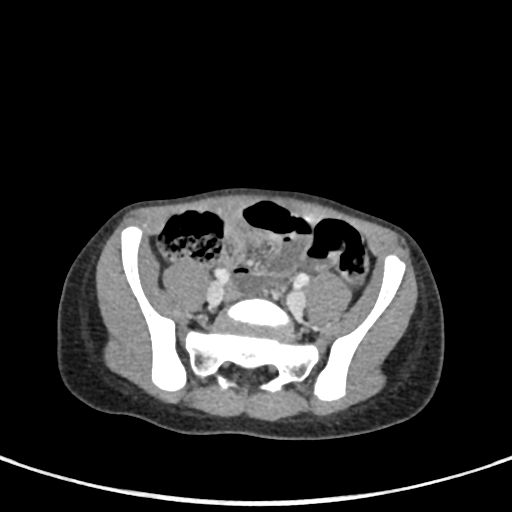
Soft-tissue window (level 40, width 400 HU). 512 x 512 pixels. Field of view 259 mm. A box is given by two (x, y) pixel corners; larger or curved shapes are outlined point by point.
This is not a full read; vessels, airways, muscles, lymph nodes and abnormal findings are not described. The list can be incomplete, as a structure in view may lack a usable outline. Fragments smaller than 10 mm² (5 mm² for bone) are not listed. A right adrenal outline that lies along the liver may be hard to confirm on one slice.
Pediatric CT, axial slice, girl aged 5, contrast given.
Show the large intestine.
Outline (187, 208) (214, 210) (220, 213) (224, 219) (222, 256) (214, 267) (205, 267) (192, 259) (169, 262) (163, 259) (158, 251) (155, 236) (163, 221) (170, 214); outline (361, 242) (365, 244) (368, 252) (368, 271) (365, 279) (361, 284) (353, 285) (347, 282) (339, 274) (336, 269) (335, 262) (338, 254) (341, 251).
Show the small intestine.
Outline (263, 198) (270, 198) (308, 216) (342, 218) (355, 226) (364, 238) (341, 249) (330, 269) (310, 272) (297, 268) (255, 293) (224, 302) (225, 286) (231, 273) (222, 262) (226, 218) (220, 208) (241, 206).
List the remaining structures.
- Bones: outline (129, 227) (135, 227) (141, 232) (137, 250) (137, 271) (143, 293) (153, 309) (161, 316) (170, 319) (174, 324) (175, 351) (185, 371) (185, 382) (175, 390) (163, 389) (156, 385) (152, 379) (150, 332) (138, 300) (128, 282) (122, 262) (122, 232); outline (191, 332) (248, 336) (293, 346) (313, 346) (317, 351) (317, 359) (301, 380) (289, 381) (271, 391) (264, 386) (274, 380) (279, 371) (270, 363) (247, 367) (226, 360) (211, 373) (205, 375) (197, 373) (193, 369) (192, 359) (186, 347) (186, 338); outline (252, 299) (266, 300) (274, 304) (285, 313) (287, 317) (286, 322) (278, 325) (261, 325) (241, 321) (230, 316) (229, 310) (235, 304); outline (389, 256) (396, 257) (404, 265) (399, 285) (389, 303) (357, 345) (347, 369) (345, 392) (336, 399) (321, 399) (314, 390) (320, 373) (328, 363) (332, 345) (337, 339) (357, 328) (373, 309) (382, 285) (384, 264)
- Skin surface: outline (226, 187) (295, 190) (324, 196) (386, 220) (416, 242) (435, 280) (444, 318) (441, 375) (431, 399) (417, 414) (385, 429) (327, 440) (278, 440) (238, 434) (195, 435) (100, 411) (69, 391) (57, 364) (57, 312) (66, 276) (86, 243) (109, 218) (131, 204)